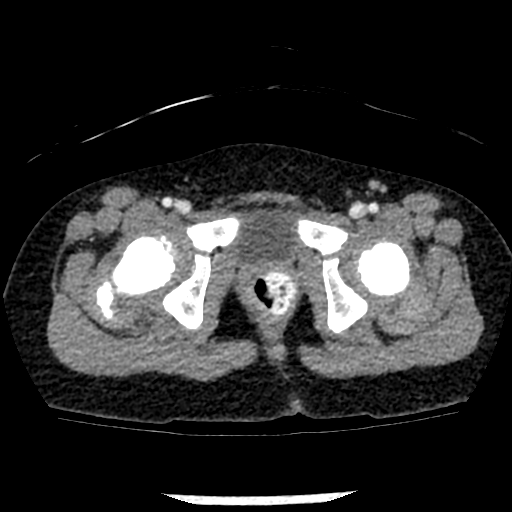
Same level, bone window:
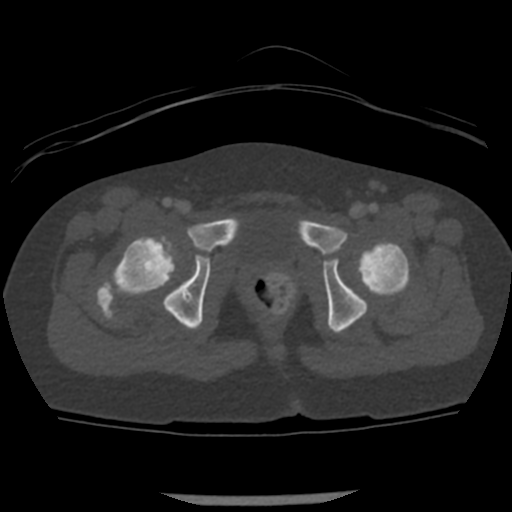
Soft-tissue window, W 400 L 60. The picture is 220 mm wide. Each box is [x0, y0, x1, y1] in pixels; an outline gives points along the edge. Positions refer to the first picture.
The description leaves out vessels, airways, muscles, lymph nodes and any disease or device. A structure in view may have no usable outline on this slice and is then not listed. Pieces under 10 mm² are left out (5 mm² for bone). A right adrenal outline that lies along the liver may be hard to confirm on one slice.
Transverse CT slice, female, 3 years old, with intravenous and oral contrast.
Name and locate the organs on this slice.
Right femoral head: [96, 281, 112, 321]; outline 145,235 163,235 168,238 173,246 174,271 171,277 157,289 134,296 126,295 117,289 112,279 112,273 123,256 126,247 135,239. Urinary bladder: outline 261,210 279,210 296,216 299,254 292,262 283,264 244,264 240,262 237,238 242,218 250,211. The rectum is at outline 264,270 286,272 293,277 298,285 297,303 284,326 276,331 263,329 258,324 242,296 242,284 245,279 251,274. The left femoral head is at [358, 242, 409, 296]. Other bones: [111, 286, 117, 294]; outline 199,254 206,256 209,260 209,277 203,299 202,320 197,327 190,329 179,322 165,309 163,301 171,291 192,274 195,268 195,257; [187, 218, 238, 251]; [298, 220, 347, 254]; outline 331,258 337,260 337,270 343,282 367,304 367,309 364,314 339,332 333,331 328,325 328,302 322,274 324,261. The outer skin contour is at outline 243,143 302,148 440,184 471,201 510,242 511,271 507,298 510,303 485,367 464,398 440,409 392,418 288,417 261,423 166,424 80,415 59,409 45,398 22,358 1,299 2,288 16,256 36,223 59,200 97,180.